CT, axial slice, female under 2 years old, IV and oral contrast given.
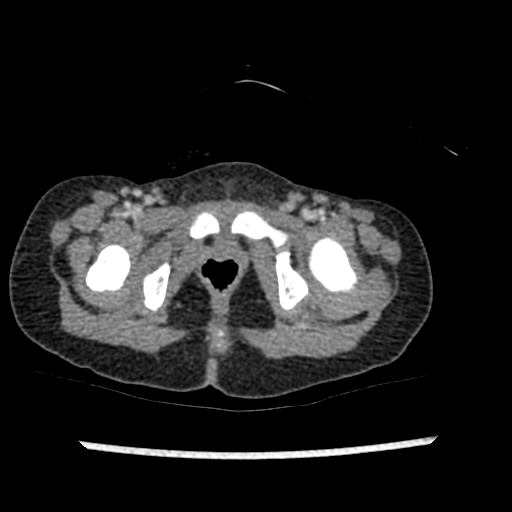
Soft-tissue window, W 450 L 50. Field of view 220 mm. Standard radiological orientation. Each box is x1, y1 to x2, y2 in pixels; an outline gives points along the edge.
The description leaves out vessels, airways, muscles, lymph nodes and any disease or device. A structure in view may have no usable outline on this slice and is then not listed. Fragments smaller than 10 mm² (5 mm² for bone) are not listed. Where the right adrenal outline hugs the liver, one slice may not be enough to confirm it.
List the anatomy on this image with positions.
[{"structure": "right proximal femur", "location": ["x1=86 y1=247 x2=128 y2=290"]},
{"structure": "rectum", "location": ["x1=201 y1=259 x2=240 y2=292"]},
{"structure": "left proximal femur", "location": ["x1=310 y1=239 x2=353 y2=288"]},
{"structure": "other bones", "location": ["x1=143 y1=264 x2=169 y2=310", "x1=190 y1=212 x2=219 y2=238", "outline [246, 211, 255, 213, 268, 226, 283, 233, 286, 236, 283, 243, 281, 245, 276, 246, 273, 240, 268, 235, 264, 235, 257, 239, 252, 238, 244, 233, 233, 232, 231, 227, 233, 221, 239, 214]", "x1=276 y1=251 x2=307 y2=309"]},
{"structure": "skin surface", "location": ["outline [220, 160, 251, 162, 296, 182, 382, 202, 410, 221, 427, 253, 433, 293, 421, 328, 401, 354, 385, 365, 346, 379, 269, 399, 238, 399, 223, 394, 210, 384, 197, 391, 164, 391, 111, 381, 57, 357, 35, 343, 20, 328, 10, 303, 10, 266, 30, 213, 51, 188, 71, 178, 92, 174, 119, 176, 142, 185, 179, 177]"]}]